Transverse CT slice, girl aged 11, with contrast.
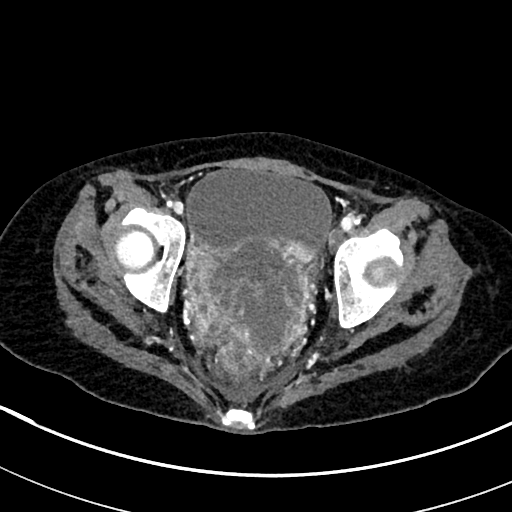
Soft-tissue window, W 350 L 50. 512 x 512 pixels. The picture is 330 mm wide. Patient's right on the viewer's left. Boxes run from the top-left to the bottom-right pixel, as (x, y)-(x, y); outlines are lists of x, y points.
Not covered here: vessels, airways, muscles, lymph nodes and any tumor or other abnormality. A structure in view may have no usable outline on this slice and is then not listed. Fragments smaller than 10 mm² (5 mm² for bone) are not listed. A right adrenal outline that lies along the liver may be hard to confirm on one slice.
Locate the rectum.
Outline (225, 345) (235, 346) (250, 355) (255, 364) (255, 371) (247, 377) (236, 378) (226, 374) (219, 369) (215, 363) (215, 354) (220, 347); about 4.3 cm² on this slice.
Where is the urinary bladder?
Outline (228, 169) (279, 174) (318, 188) (327, 198) (331, 210) (327, 234) (320, 248) (312, 253) (267, 236) (250, 238) (224, 251) (200, 247) (192, 237) (188, 222) (189, 195) (203, 178); about 39.8 cm² on this slice.
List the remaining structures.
Right femoral head: outline (131, 231) (141, 231) (145, 233) (151, 239) (154, 246) (154, 255) (151, 260) (147, 264) (138, 268) (127, 268) (121, 265) (116, 259) (114, 251) (114, 246) (117, 239) (127, 232); about 5.2 cm² on this slice
Uterus and cervix: outline (257, 238) (291, 244) (317, 259) (308, 288) (308, 314) (299, 337) (289, 348) (266, 359) (260, 359) (232, 343) (212, 348) (198, 346) (192, 337) (185, 298) (185, 260) (189, 243) (191, 241) (203, 250) (220, 254); about 52.7 cm² on this slice
Left femoral head: (372, 267)-(385, 282)
Other bones: outline (138, 207) (149, 213) (167, 215) (180, 223) (184, 230) (183, 251) (171, 281) (167, 307) (164, 311) (160, 311) (137, 298) (129, 290) (124, 279) (126, 274) (145, 273) (154, 267) (164, 254) (164, 246) (146, 227) (133, 223) (122, 223) (129, 212); outline (232, 409) (248, 412) (251, 415) (251, 420) (254, 426) (250, 428) (246, 423) (240, 420) (233, 420) (230, 423) (225, 424) (222, 419); outline (381, 229) (388, 230) (399, 240) (401, 265) (388, 255) (380, 256) (365, 264) (361, 276) (374, 288) (394, 286) (395, 291) (371, 317) (351, 327) (343, 327) (339, 320) (334, 279) (336, 254) (347, 240) (354, 237) (367, 237)
Outer skin contour: outline (239, 132) (292, 134) (351, 152) (411, 176) (510, 229) (510, 353) (494, 363) (464, 392) (417, 409) (346, 425) (240, 437) (107, 403) (62, 377) (24, 363) (1, 347) (0, 233) (39, 187) (71, 168) (118, 152) (172, 140)